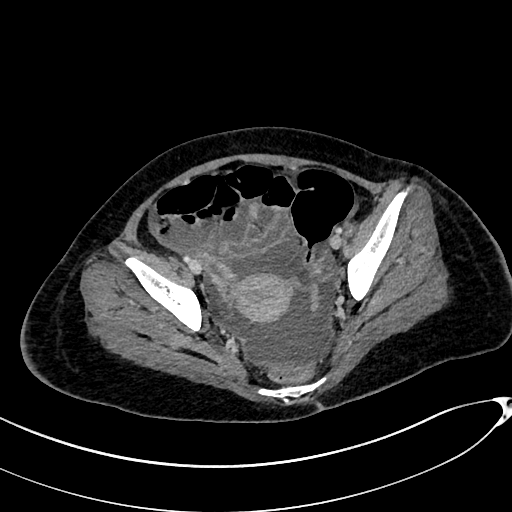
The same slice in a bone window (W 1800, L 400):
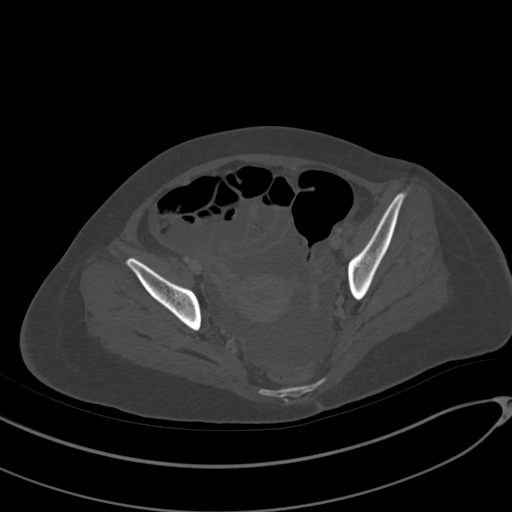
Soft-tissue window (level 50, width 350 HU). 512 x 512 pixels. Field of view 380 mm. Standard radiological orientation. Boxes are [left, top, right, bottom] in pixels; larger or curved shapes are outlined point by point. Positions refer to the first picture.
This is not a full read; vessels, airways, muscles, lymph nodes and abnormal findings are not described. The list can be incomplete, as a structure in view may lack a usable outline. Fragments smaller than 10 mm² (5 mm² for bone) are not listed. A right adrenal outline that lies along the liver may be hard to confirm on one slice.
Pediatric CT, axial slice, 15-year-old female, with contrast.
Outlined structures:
Small intestine: outline 245,163 274,167 293,182 295,193 288,213 291,228 301,246 300,270 295,276 252,270 230,280 206,268 189,254 171,251 148,229 150,207 165,191 205,172 233,169
Gonad (ovary): outline 213,274 221,277 231,284 229,304 221,298 219,293 213,286 211,282 211,277
Uterus and cervix: outline 258,272 285,276 290,278 295,285 293,296 285,313 273,321 259,322 247,318 235,307 232,300 232,289 236,282 247,274
Rectum: [267, 360, 316, 383]
Large intestine: outline 310,166 328,168 344,175 351,182 356,195 354,213 336,224 330,237 316,249 315,269 312,271 302,265 303,243 292,226 290,215 290,205 296,194 295,175 300,169
Skeleton: outline 130,257 134,257 161,276 171,282 190,289 195,294 201,313 201,323 198,330 193,330 188,327 148,293 135,273 126,264 126,260; outline 323,378 325,379 319,385 310,391 300,393 297,396 285,395 280,397 277,395 265,395 259,392 261,389 276,391 289,387 309,386; outline 401,192 404,192 405,196 399,209 390,244 374,274 368,290 361,299 357,300 349,289 347,275 348,263 368,242 387,207 395,196
Outer skin contour: outline 264,126 317,132 381,156 410,162 424,168 457,193 493,236 510,266 510,339 491,351 440,363 367,397 280,423 219,423 144,417 71,397 41,381 29,369 22,355 20,336 24,318 48,275 95,212 134,173 163,152 199,137